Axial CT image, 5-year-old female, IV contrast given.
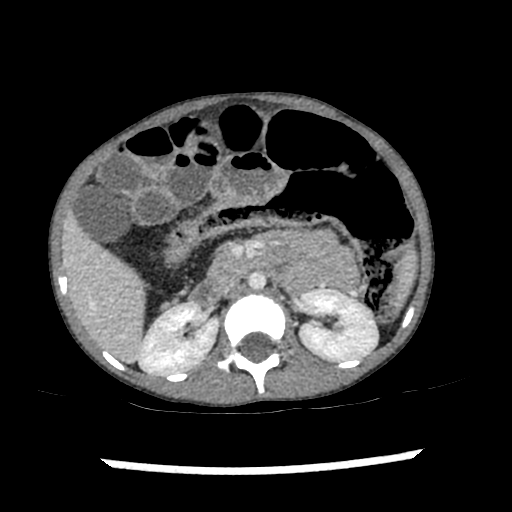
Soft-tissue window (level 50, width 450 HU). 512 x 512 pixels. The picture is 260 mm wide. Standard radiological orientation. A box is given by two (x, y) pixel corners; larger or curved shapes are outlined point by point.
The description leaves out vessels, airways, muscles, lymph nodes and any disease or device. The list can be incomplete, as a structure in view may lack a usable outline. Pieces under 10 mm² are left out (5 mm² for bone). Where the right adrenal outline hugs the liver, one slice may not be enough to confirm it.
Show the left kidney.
Outline (320, 288) (337, 290) (367, 310) (378, 331) (377, 344) (371, 352) (355, 359) (332, 362) (317, 356) (302, 343) (299, 329) (303, 324) (328, 331) (339, 330) (344, 325) (344, 321) (337, 315) (312, 313) (304, 307) (302, 294); about 10.4 cm² on this slice.
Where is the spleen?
Outline (411, 248) (415, 249) (418, 254) (417, 271) (415, 279) (402, 309) (395, 314) (393, 310) (399, 275) (403, 260) (408, 250); about 2.3 cm² on this slice.
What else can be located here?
- Spinal canal: (240, 334)-(272, 362)
- Liver: outline (70, 211) (80, 231) (135, 272) (143, 284) (141, 334) (136, 359) (131, 363) (117, 358) (98, 344) (74, 309) (62, 256) (63, 227); about 18.9 cm² on this slice
- Gallbladder: outline (87, 184) (101, 186) (109, 190) (124, 203) (129, 217) (129, 227) (126, 234) (117, 241) (97, 243) (76, 222) (73, 211) (74, 203) (78, 191); about 6.6 cm² on this slice
- Pancreas: outline (224, 246) (229, 246) (231, 255) (237, 260) (242, 256) (247, 257) (247, 264) (245, 270) (229, 284) (226, 284) (222, 278) (209, 275) (208, 273) (217, 252); about 2.3 cm² on this slice
- Duodenum: (189, 278)-(224, 308); (249, 258)-(265, 270); about 2.4 cm² on this slice
- Small intestine: outline (184, 115) (213, 124) (222, 146) (231, 155) (261, 152) (277, 169) (286, 173) (280, 189) (266, 199) (237, 202) (220, 200) (208, 192) (201, 200) (182, 209) (171, 221) (149, 225) (135, 223) (125, 200) (99, 182) (94, 176) (95, 171) (131, 135); outline (319, 226) (329, 227) (342, 244) (353, 250) (359, 267) (360, 284) (348, 291) (334, 286) (315, 286) (292, 297) (269, 276) (264, 243) (251, 238) (271, 230); about 45.5 cm² on this slice
- Large intestine: outline (283, 108) (315, 112) (352, 127) (378, 152) (401, 185) (415, 216) (417, 239) (401, 260) (393, 293) (391, 321) (377, 321) (363, 302) (365, 279) (356, 249) (349, 238) (328, 221) (226, 231) (204, 239) (185, 258) (175, 263) (167, 260) (165, 240) (173, 227) (217, 203) (261, 202) (282, 190) (288, 172) (267, 156) (265, 135) (270, 118); (218, 104)-(263, 153); about 56.5 cm² on this slice
- Right kidney: outline (187, 302) (195, 302) (201, 311) (183, 325) (182, 337) (185, 340) (197, 338) (203, 332) (206, 321) (215, 316) (219, 326) (211, 349) (201, 362) (185, 371) (169, 375) (147, 373) (138, 364) (144, 336) (161, 314); about 9.8 cm² on this slice
- Skeleton: (58, 276)-(67, 293); (103, 351)-(124, 369); (167, 373)-(186, 382); outline (234, 351) (253, 363) (260, 363) (274, 353) (278, 355) (278, 364) (268, 369) (265, 373) (263, 380) (263, 391) (261, 393) (258, 390) (258, 387) (253, 376) (246, 369) (239, 368) (233, 360) (227, 365) (227, 370) (218, 366) (218, 362) (225, 360); (224, 294)-(285, 347); (339, 359)-(359, 368); (402, 308)-(413, 326)
- Outer skin contour: outline (250, 92) (279, 92) (314, 100) (378, 136) (395, 150) (413, 175) (429, 217) (433, 239) (433, 277) (429, 298) (415, 331) (401, 350) (361, 381) (332, 395) (237, 407) (201, 407) (165, 401) (110, 375) (72, 337) (58, 309) (50, 279) (48, 235) (52, 213) (71, 173) (106, 141) (134, 128) (156, 112) (185, 100)